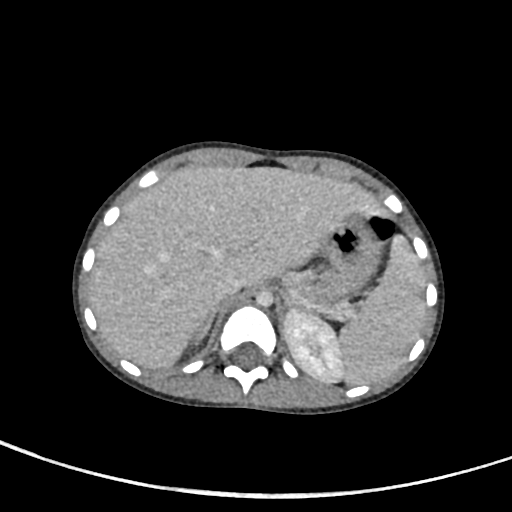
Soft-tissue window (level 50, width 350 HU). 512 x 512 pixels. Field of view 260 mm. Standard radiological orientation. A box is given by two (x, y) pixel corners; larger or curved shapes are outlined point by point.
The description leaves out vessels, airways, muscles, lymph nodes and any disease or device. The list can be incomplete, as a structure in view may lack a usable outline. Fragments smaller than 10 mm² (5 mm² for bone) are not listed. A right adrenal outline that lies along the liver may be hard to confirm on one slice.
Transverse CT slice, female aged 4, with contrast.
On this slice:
Liver: outline (191, 167) (271, 169) (339, 180) (375, 196) (395, 218) (362, 211) (350, 213) (310, 256) (275, 277) (252, 286) (244, 285) (235, 277) (221, 277) (214, 286) (215, 304) (197, 325) (177, 360) (164, 367) (149, 368) (124, 358) (104, 335) (90, 300) (91, 273) (98, 251) (125, 206) (166, 176)
Right adrenal: (196, 306)-(219, 341)
Vertebral canal: (232, 345)-(259, 369)
Pancreas: outline (289, 272) (297, 273) (304, 278) (313, 290) (320, 297) (328, 300) (329, 303) (327, 305) (314, 303) (307, 299) (298, 290) (286, 285) (283, 281) (283, 277)
Left kidney: outline (291, 308) (316, 316) (333, 329) (342, 354) (341, 360) (344, 368) (343, 378) (340, 381) (329, 383) (320, 381) (295, 363) (283, 336) (284, 316)
Stomach: outline (350, 217) (361, 218) (379, 240) (382, 251) (380, 266) (373, 279) (359, 292) (341, 300) (328, 299) (320, 295) (314, 287) (312, 270) (314, 256) (329, 235)
Spleen: outline (398, 235) (408, 243) (423, 275) (425, 309) (421, 328) (407, 355) (391, 373) (373, 383) (349, 386) (345, 381) (346, 367) (339, 332) (380, 285) (390, 258) (392, 241)
Large bowel: outline (362, 214) (372, 214) (394, 222) (395, 231) (393, 235) (387, 241) (382, 241) (370, 224) (362, 216)
Bone: (83, 249)-(94, 270); (84, 309)-(96, 329); (104, 207)-(119, 225); (121, 360)-(140, 375); (140, 171)-(157, 186); (183, 361)-(202, 372); (221, 306)-(275, 354); outline (229, 366) (238, 367) (244, 372) (249, 372) (257, 367) (263, 367) (267, 371) (267, 376) (264, 378) (256, 378) (251, 383) (248, 390) (244, 392) (241, 383) (235, 377) (227, 376) (224, 373) (224, 370); (284, 361)-(297, 377); (347, 386)-(367, 397); (385, 195)-(401, 211); (409, 339)-(424, 360); (413, 238)-(427, 258); (426, 284)-(436, 305)
Body surface (skin): outline (205, 141) (345, 154) (378, 170) (404, 194) (433, 240) (444, 287) (443, 315) (435, 343) (424, 363) (405, 384) (372, 403) (331, 413) (296, 414) (203, 407) (175, 403) (144, 393) (116, 377) (93, 355) (80, 331) (72, 298) (74, 263) (91, 219) (109, 195) (145, 163) (178, 146)